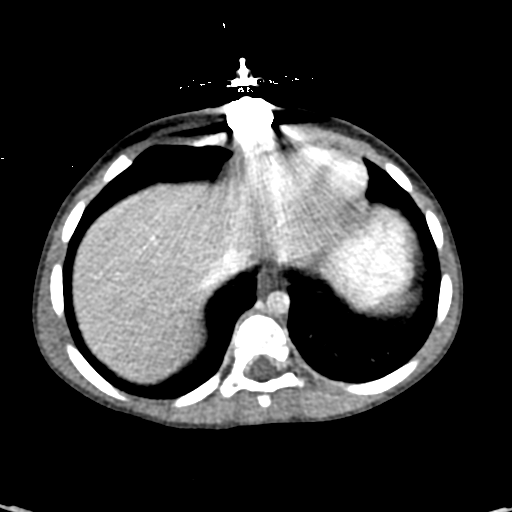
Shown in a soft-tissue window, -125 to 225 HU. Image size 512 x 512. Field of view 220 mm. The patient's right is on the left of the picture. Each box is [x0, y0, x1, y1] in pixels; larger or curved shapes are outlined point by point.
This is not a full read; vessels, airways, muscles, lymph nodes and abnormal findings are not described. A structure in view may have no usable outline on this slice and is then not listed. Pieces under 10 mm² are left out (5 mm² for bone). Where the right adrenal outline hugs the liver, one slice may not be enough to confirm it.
Axial CT image, 2-year-old female, with contrast.
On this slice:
- Right lung: outline 154,146 215,146 226,150 229,155 212,175 155,180 122,195 91,221 77,243 69,275 73,320 86,350 124,384 119,385 100,373 76,342 65,305 64,265 72,237 90,203 143,152; outline 243,281 254,282 255,299 235,320 218,367 197,386 187,391 172,393 171,388 167,385 189,371 201,359 210,344 212,334 210,313 213,302
- Liver: outline 238,175 256,177 282,199 327,194 351,206 360,222 333,243 312,270 263,261 240,271 215,289 205,303 204,344 184,366 167,378 143,384 118,375 90,350 76,320 73,271 84,236 108,210 148,188 209,185
- Heart: outline 301,143 328,146 359,156 367,175 365,192 360,201 350,203 323,190 283,197 274,192 258,175 249,173 244,168 245,160 252,156
- Spinal canal: [249, 356, 276, 381]
- Esophagus: [258, 268, 278, 296]
- Left lung: outline 368,163 382,170 411,199 423,217 435,249 439,287 433,322 417,349 387,373 372,379 356,380 340,371 332,372 332,360 328,355 324,369 310,363 293,341 288,322 292,306 291,288 321,298 331,311 334,322 357,340 389,336 404,338 405,332 417,322 430,280 422,234 403,207 393,201 370,196 with a hole 324,337 334,340 332,344 341,356 339,360 328,350 321,355 317,352 with a hole 344,345 355,356 356,368 341,349
- Stomach: outline 376,206 393,210 410,226 416,241 415,269 409,286 401,294 371,310 359,311 350,307 324,280 320,266 327,252 356,231
- Spleen: [378, 293, 411, 312]
- Bones: [50, 265, 63, 314]; [62, 201, 84, 241]; outline 68,346 74,348 88,364 124,399 117,398 103,392 89,381 77,369 70,359 67,351; [104, 155, 130, 181]; [175, 375, 218, 406]; outline 253,315 271,318 279,326 286,338 284,345 288,352 283,361 263,353 255,355 245,365 242,374 248,379 263,383 291,373 302,384 280,387 273,391 252,391 242,388 226,397 220,391 220,387 234,367 236,359 234,336 241,324; [258, 395, 270, 407]; outline 413,361 416,362 416,364 412,371 401,381 382,392 375,394 356,394 347,389 349,386 352,385 365,384 383,378; [386, 163, 411, 191]; [426, 211, 442, 247]; [438, 275, 452, 321]
- Skin surface: outline 242,94 253,94 289,112 330,116 354,124 386,144 413,169 441,209 457,253 462,296 455,334 432,368 406,389 365,411 338,419 190,429 155,423 102,405 57,375 42,355 34,334 34,283 52,223 79,180 122,138 161,118 218,106